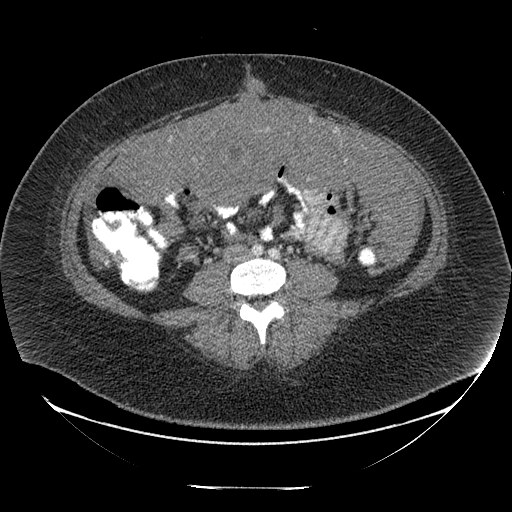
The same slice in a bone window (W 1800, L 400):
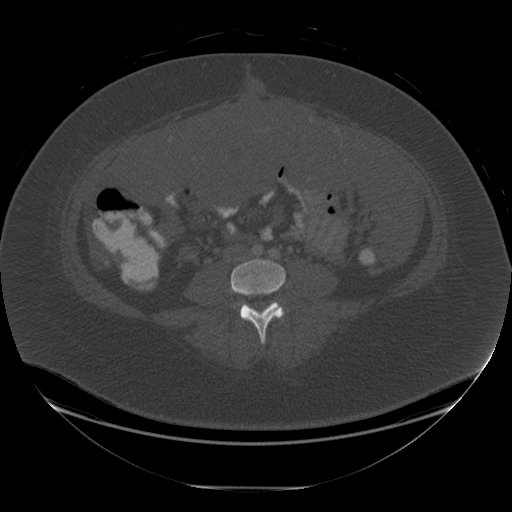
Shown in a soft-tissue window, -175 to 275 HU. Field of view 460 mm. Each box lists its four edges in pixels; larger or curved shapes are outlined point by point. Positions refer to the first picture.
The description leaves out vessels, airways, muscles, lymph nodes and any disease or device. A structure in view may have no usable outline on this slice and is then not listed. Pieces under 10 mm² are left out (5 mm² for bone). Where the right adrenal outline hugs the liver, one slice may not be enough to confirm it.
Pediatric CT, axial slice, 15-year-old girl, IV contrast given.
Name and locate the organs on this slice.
[{"structure": "small intestine", "location": ["outline (183, 186) (189, 186) (191, 189) (190, 195) (180, 202) (181, 208) (177, 212) (178, 218) (186, 228) (186, 236) (182, 239) (177, 239) (163, 250) (147, 236) (146, 232) (159, 220) (161, 204) (164, 197)", "outline (213, 203) (227, 206) (243, 204) (239, 212) (232, 217) (232, 220) (239, 228) (239, 232) (237, 236) (234, 238) (229, 240) (223, 238) (218, 228) (218, 222) (212, 212) (211, 205)", "outline (273, 186) (276, 186) (278, 188) (278, 192) (274, 200) (265, 207) (259, 206) (256, 200) (266, 190)", "outline (278, 203) (286, 204) (286, 219) (273, 231) (273, 235) (269, 241) (263, 241) (258, 237) (257, 230) (259, 226) (266, 224) (271, 219) (273, 214) (273, 208)", "outline (283, 163) (286, 166) (286, 179) (291, 184) (307, 192) (332, 188) (339, 194) (343, 207) (346, 190) (349, 188) (354, 191) (356, 209) (350, 218) (354, 224) (354, 231) (349, 237) (344, 253) (345, 263) (341, 269) (304, 251) (296, 240) (281, 239) (278, 236) (293, 223) (293, 213) (299, 206) (298, 201) (275, 179) (274, 173)"]},
{"structure": "large intestine", "location": ["outline (103, 185) (121, 188) (154, 215) (154, 221) (146, 229) (145, 236) (160, 250) (162, 256) (158, 286) (151, 293) (142, 294) (129, 287) (122, 280) (114, 258) (92, 234) (91, 223) (97, 213) (94, 199)", "outline (367, 245) (371, 246) (378, 252) (379, 263) (376, 266) (368, 267) (360, 263) (358, 260) (357, 254) (359, 249)"]},
{"structure": "bones", "location": ["outline (256, 258) (270, 260) (280, 265) (285, 272) (284, 283) (277, 290) (266, 294) (256, 293) (245, 295) (233, 291) (230, 286) (232, 271) (239, 264)", "outline (273, 301) (277, 302) (282, 307) (284, 313) (280, 318) (274, 317) (268, 323) (265, 332) (265, 341) (262, 343) (260, 340) (258, 330) (253, 323) (249, 320) (243, 319) (240, 316) (240, 307) (243, 303) (245, 303) (251, 308) (261, 312)"]},
{"structure": "skin surface", "location": ["outline (231, 53) (295, 54) (356, 68) (412, 97) (452, 135) (473, 166) (492, 204) (511, 260) (511, 287) (500, 331) (494, 350) (477, 377) (386, 413) (341, 425) (288, 431) (209, 429) (165, 423) (126, 411) (23, 359) (3, 300) (0, 239) (13, 195) (39, 150) (73, 111) (116, 80) (169, 60)"]}]